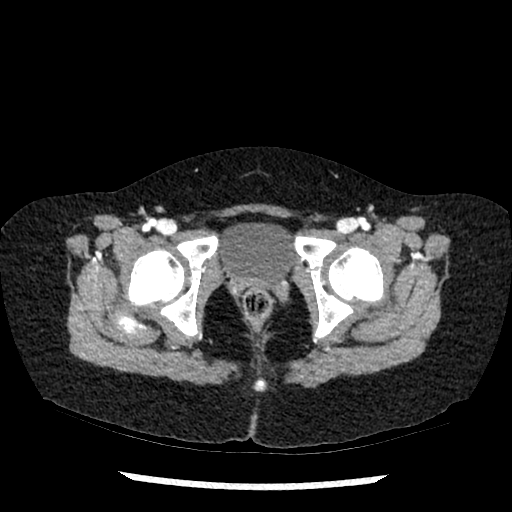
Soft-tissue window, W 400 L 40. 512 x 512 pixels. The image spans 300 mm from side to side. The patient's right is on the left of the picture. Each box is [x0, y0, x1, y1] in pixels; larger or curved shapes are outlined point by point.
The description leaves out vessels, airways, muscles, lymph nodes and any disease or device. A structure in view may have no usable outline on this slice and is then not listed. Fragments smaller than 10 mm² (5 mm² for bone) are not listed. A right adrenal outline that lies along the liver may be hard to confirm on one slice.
Axial CT image, 8-year-old girl, IV contrast given.
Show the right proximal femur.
Outline 116,312 122,312 129,315 143,325 146,328 145,330 137,334 129,334 123,331 114,323 112,319 113,315; [128, 249, 184, 304].
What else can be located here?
Urinary bladder: outline 252,221 283,225 293,235 295,241 293,265 284,279 278,283 235,275 225,270 222,265 219,242 223,230 233,224
Rectum: [243, 287, 273, 330]
Uterus and cervix: [234, 277, 273, 288]
Left proximal femur: [329, 248, 383, 302]
Other bones: outline 209,236 213,236 217,240 217,246 214,252 205,259 202,264 195,301 195,322 197,331 193,335 188,335 166,317 162,313 162,309 167,302 178,294 180,296 183,295 191,284 192,269 187,258 180,251 179,245 189,240; outline 300,236 329,240 334,244 334,247 323,258 319,269 321,285 326,293 330,295 336,293 345,299 351,309 349,314 321,337 316,335 319,315 310,266 296,249 296,239
Skin surface: outline 243,146 272,146 306,152 347,166 404,192 474,194 496,203 509,215 510,298 485,367 464,398 434,418 413,427 337,445 272,449 246,442 205,445 153,437 69,411 43,395 22,358 1,298 1,225 22,207 40,198 116,190 186,158